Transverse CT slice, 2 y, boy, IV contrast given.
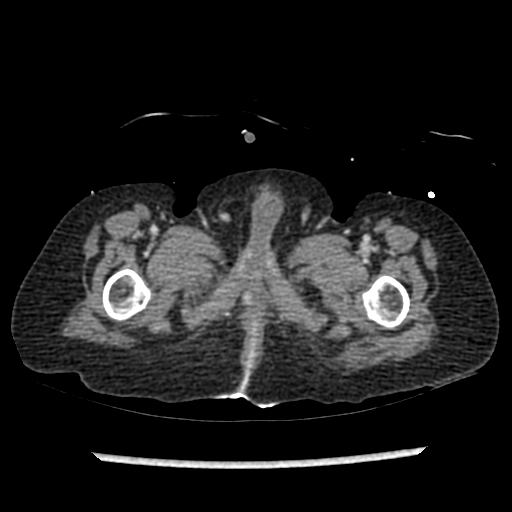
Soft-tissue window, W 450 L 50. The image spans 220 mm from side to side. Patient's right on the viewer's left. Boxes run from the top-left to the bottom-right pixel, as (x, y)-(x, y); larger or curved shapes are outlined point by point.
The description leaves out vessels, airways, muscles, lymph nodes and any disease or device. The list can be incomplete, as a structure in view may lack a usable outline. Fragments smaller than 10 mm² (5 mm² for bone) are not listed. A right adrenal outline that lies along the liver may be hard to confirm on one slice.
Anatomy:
Right proximal femur: (103, 270)-(148, 319); about 3.1 cm² on this slice
Left proximal femur: (363, 276)-(408, 327); about 3.1 cm² on this slice
Outer skin contour: outline (268, 168) (292, 170) (314, 178) (342, 210) (373, 194) (389, 193) (428, 202) (445, 212) (473, 247) (497, 305) (497, 335) (483, 365) (471, 375) (445, 385) (357, 403) (293, 402) (259, 406) (238, 400) (165, 403) (114, 397) (98, 393) (70, 376) (38, 371) (25, 361) (12, 328) (16, 295) (56, 225) (79, 201) (111, 186) (155, 183) (167, 188) (181, 202) (188, 202) (220, 178)